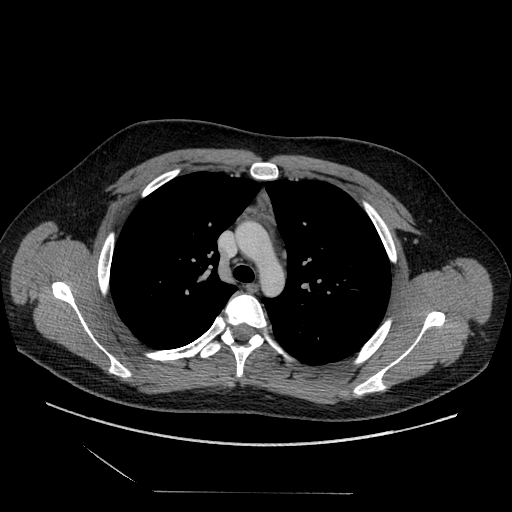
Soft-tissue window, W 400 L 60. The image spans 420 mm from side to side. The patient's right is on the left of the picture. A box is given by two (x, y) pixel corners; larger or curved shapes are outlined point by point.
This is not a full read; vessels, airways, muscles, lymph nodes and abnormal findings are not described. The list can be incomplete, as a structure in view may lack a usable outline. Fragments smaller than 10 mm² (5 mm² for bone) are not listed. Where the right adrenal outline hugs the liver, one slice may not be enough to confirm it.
Axial CT, 15-year-old boy, IV and oral contrast given.
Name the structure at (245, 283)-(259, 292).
Esophagus.
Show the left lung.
Outline (277, 180) (326, 182) (344, 192) (373, 225) (389, 263) (389, 297) (381, 320) (354, 351) (336, 361) (305, 363) (289, 353) (276, 338) (264, 304) (264, 299) (276, 298) (284, 291) (288, 279) (286, 242) (266, 190) (268, 182) with a hole (309, 255) (312, 260) (303, 266) (301, 262) with a hole (303, 281) (310, 283) (310, 292) (300, 288) with a hole (349, 287) (357, 287) (362, 291) (349, 290).
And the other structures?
- Right lung: outline (196, 172) (244, 178) (256, 182) (259, 190) (215, 240) (218, 254) (215, 272) (222, 282) (235, 287) (235, 290) (198, 337) (184, 345) (164, 349) (139, 339) (122, 320) (112, 296) (110, 269) (116, 243) (135, 208) (175, 178) with a hole (212, 249) (213, 255) (207, 258) (205, 255) with a hole (209, 263) (214, 269) (205, 282) (197, 284) (195, 279)
- Spinal canal: (233, 324)-(252, 341)
- Thymus: outline (261, 188) (264, 190) (267, 196) (272, 213) (273, 222) (268, 218) (260, 215) (246, 215) (236, 221) (237, 218) (255, 199)
- Bones: outline (55, 282) (63, 282) (69, 287) (79, 314) (93, 338) (99, 345) (86, 331) (75, 309) (68, 302) (57, 298) (53, 294) (52, 284); outline (111, 232) (113, 233) (113, 246) (111, 252) (111, 260) (109, 264) (107, 286) (105, 291) (103, 292) (98, 280) (98, 263) (106, 239); outline (106, 353) (111, 355) (130, 374) (128, 376) (122, 376) (112, 373) (110, 371) (112, 363) (109, 356); outline (176, 169) (179, 171) (174, 176) (156, 187) (146, 195) (142, 194) (146, 187) (156, 178) (171, 170); outline (220, 317) (224, 323) (224, 326) (223, 329) (210, 340) (212, 343) (215, 342) (219, 344) (219, 348) (212, 354) (206, 357) (202, 357) (200, 355) (202, 351) (199, 350) (193, 355) (179, 357) (173, 360) (159, 360) (149, 357) (147, 355) (150, 353) (176, 349) (186, 346) (203, 335) (212, 326) (215, 320); (221, 329)-(233, 344); (226, 295)-(265, 327); outline (256, 334) (260, 336) (263, 340) (260, 345) (255, 347) (247, 355) (243, 363) (242, 372) (240, 375) (238, 375) (236, 357) (231, 346) (242, 346) (245, 348) (249, 347) (251, 345) (249, 342) (250, 339); (251, 163)-(277, 178); outline (266, 336) (281, 350) (281, 353) (272, 346) (266, 338); outline (433, 311) (441, 312) (444, 315) (444, 322) (440, 326) (430, 326) (426, 328) (412, 348) (401, 359) (387, 368) (381, 377) (381, 382) (384, 386) (383, 389) (365, 391) (360, 394) (356, 393) (354, 391) (356, 387) (367, 381) (379, 371) (389, 366) (414, 344) (422, 330) (427, 315); outline (387, 321) (389, 321) (390, 324) (383, 341) (369, 357) (363, 361) (357, 362) (356, 360) (364, 345); outline (365, 203) (368, 204) (374, 210) (385, 224) (391, 236) (395, 249) (394, 261) (389, 257) (376, 226) (366, 210) (364, 204)
- Skin surface: outline (166, 118) (213, 122) (273, 136) (352, 138) (395, 150) (422, 166) (459, 209) (491, 239) (510, 269) (510, 290) (503, 318) (483, 369) (456, 390) (405, 413) (360, 423) (322, 423) (248, 413) (183, 415) (132, 409) (89, 395) (27, 357) (16, 343) (2, 295) (1, 234) (31, 200) (113, 134) (137, 122)